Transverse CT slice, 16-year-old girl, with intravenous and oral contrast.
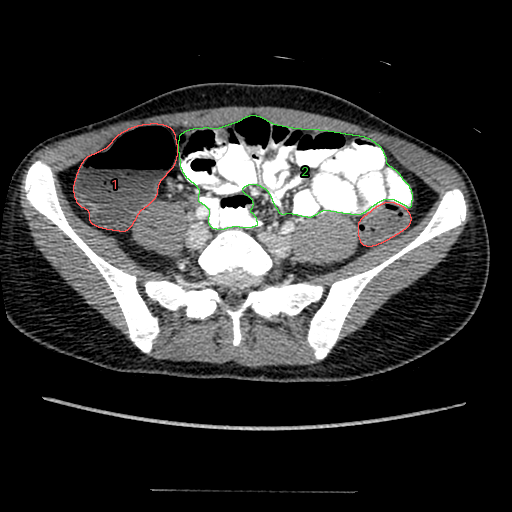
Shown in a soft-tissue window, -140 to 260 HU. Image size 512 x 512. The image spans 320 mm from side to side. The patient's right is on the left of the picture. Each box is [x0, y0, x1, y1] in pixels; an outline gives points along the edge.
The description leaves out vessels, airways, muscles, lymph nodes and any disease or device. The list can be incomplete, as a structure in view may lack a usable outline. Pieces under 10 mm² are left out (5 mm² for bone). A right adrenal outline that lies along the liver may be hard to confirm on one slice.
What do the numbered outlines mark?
1: large intestine
2: small intestine
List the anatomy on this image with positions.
| Label | Position |
|---|---|
| Small intestine | outline 249,115 293,128 328,130 371,139 383,150 386,162 409,185 411,206 384,199 361,214 329,210 311,217 281,214 264,188 249,184 242,190 252,199 250,211 256,217 257,225 212,228 208,223 209,210 198,201 199,190 180,167 179,135 193,128 218,128 |
| Large intestine | outline 150,123 163,124 173,130 177,144 173,167 160,181 155,198 139,212 127,230 106,229 92,224 88,211 76,202 73,192 81,163 87,156 105,148 121,132; [358, 202, 411, 246] |
| Bones | outline 36,162 44,164 51,171 59,205 67,223 77,236 104,261 135,278 137,292 157,321 158,331 148,351 139,348 132,340 123,312 97,267 66,233 29,201 25,188 26,176; outline 160,281 170,282 181,287 185,291 198,291 204,289 213,290 218,296 215,309 209,315 199,318 188,316 184,305 180,305 175,309 166,307 151,297 146,291 146,284 148,282; [198, 230, 271, 275]; outline 293,284 319,286 321,288 321,295 318,299 310,302 294,315 279,312 265,316 259,314 248,305 241,312 239,317 241,339 235,344 234,327 230,312 239,310 251,292; outline 453,190 458,190 463,196 464,219 455,227 407,251 381,269 363,287 352,304 335,342 322,358 318,358 308,340 308,334 311,321 326,300 332,285 370,270 402,250 423,231 444,195 |
| Skin surface | outline 210,82 290,84 318,89 363,108 452,158 466,173 475,190 489,243 485,289 463,327 447,341 407,365 386,373 337,383 271,383 129,374 60,355 23,335 6,311 1,297 0,272 1,214 12,179 23,159 53,136 109,118 171,90 |